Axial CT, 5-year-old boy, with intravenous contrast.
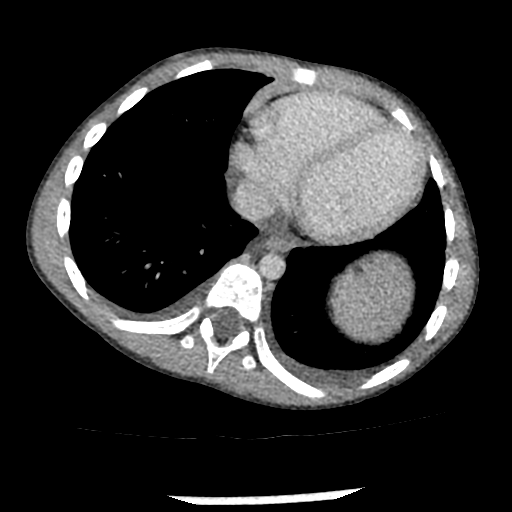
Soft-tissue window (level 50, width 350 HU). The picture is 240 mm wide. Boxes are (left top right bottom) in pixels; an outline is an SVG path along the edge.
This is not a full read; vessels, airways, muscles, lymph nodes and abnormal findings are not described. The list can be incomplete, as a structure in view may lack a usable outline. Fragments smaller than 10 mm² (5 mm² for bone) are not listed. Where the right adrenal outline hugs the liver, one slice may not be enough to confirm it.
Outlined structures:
The spinal canal is at (212 308 241 338). The left lung is at outline M430 179L439 191L445 248L441 285L433 308L419 332L392 357L358 369L316 367L289 355L274 332L272 297L286 271L290 253L295 248L349 246L373 240L422 200Z with a hole M374 247L396 249L411 261L418 285V301L399 336L387 344L370 348L354 345L342 338L325 319L322 304L331 275L354 257Z. The heart is at outline M302 91L333 92L369 104L403 126L423 150L427 169L419 195L399 217L369 237L342 244L316 242L256 217L236 191L231 153L241 129L268 101Z. Thymus at outline M276 82H288L298 84L307 87V89L287 91L274 95L265 101L247 117L244 118L246 109L257 92L262 88Z. The esophagus is at (265 236 290 251). Liver: outline M374 253L390 254L408 266L412 279V297L403 322L391 336L378 342H365L351 337L338 326L331 308V295L334 283L348 266Z. The bones are at (57 199 69 236); (64 257 87 299); (65 156 82 185); (84 123 105 147); outline M194 308H197L198 310L197 316L183 329L175 333L153 334L132 332L121 329L117 327L114 323L115 320L146 322L164 321L176 318Z; (118 88 146 112); (177 60 211 76); (181 336 193 347); outline M205 318L209 319L212 326L213 332L210 336V341L218 348H225L229 346L234 338L243 331H246L248 333L247 343L238 348L230 350L217 363L211 372L208 371V345L200 331V325Z; (207 264 261 320); (242 356 254 368); outline M259 328L263 331V337L267 346L279 364L294 377L319 390L323 395L319 397H310L297 392L275 376L261 362L255 338V332Z; (294 68 314 84); outline M403 359L407 360L408 364L400 372L376 385L370 387H362L377 373Z; (392 109 412 129); (426 306 446 339); (430 156 444 186); (444 260 458 289); (445 209 454 239). Skin surface: outline M203 48L255 50L362 72L408 97L435 129L457 173L471 215L479 265L477 292L467 319L451 341L398 385L351 405L319 410H289L246 401L160 373L126 356L71 313L36 273L26 243L28 215L37 188L60 148L96 108L138 74L168 57Z.